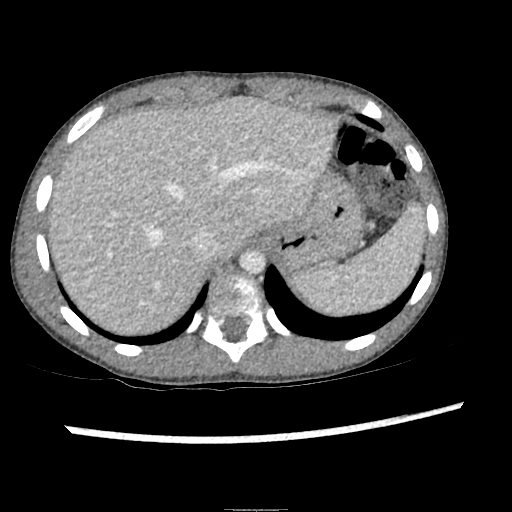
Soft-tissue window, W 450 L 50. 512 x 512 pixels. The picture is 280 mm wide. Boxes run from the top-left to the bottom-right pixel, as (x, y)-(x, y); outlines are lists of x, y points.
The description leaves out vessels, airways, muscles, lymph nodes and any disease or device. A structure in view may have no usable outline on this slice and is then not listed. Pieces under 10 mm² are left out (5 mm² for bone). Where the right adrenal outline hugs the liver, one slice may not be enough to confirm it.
CT, axial slice, boy aged 10, contrast-enhanced.
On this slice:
Spinal canal at outline (229, 316) (240, 317) (246, 323) (246, 328) (244, 332) (239, 338) (235, 340) (229, 340) (224, 331) (224, 323). Right lung: outline (204, 288) (206, 292) (203, 302) (193, 312) (193, 316) (189, 324) (178, 335) (166, 341) (138, 345) (135, 343) (122, 342) (120, 340) (108, 336) (105, 333) (108, 333) (115, 337) (135, 338) (137, 336) (151, 336) (153, 334) (158, 334) (163, 330) (167, 330) (171, 326) (173, 326) (192, 307) (198, 295). Left lung at outline (271, 266) (279, 273) (289, 291) (306, 308) (328, 318) (347, 318) (377, 312) (397, 300) (418, 274) (419, 276) (403, 306) (380, 327) (348, 339) (321, 339) (295, 333) (278, 318) (264, 291) (266, 271); (359, 116)-(379, 128). Liver: outline (240, 96) (299, 110) (324, 112) (337, 119) (335, 137) (304, 213) (295, 219) (259, 229) (230, 259) (218, 255) (218, 236) (214, 231) (196, 230) (189, 238) (190, 258) (196, 262) (209, 260) (210, 264) (185, 311) (166, 327) (151, 333) (123, 334) (101, 326) (74, 301) (52, 255) (50, 202) (64, 163) (85, 138) (120, 116) (140, 111) (191, 110). Spleen: outline (413, 201) (420, 202) (423, 207) (424, 237) (416, 269) (397, 296) (377, 309) (346, 315) (322, 313) (303, 299) (294, 284) (294, 272) (352, 259) (380, 239). Stomach at outline (330, 169) (342, 176) (359, 197) (363, 214) (361, 237) (357, 245) (340, 258) (295, 268) (285, 267) (256, 242) (255, 235) (268, 227) (301, 218) (310, 205) (319, 177). The large intestine is at outline (343, 119) (385, 137) (398, 149) (407, 163) (417, 184) (419, 196) (411, 199) (397, 218) (384, 216) (371, 209) (353, 183) (336, 167) (333, 150). Bones: outline (48, 175) (52, 181) (52, 190) (50, 197) (44, 208) (41, 211) (39, 211) (36, 206) (36, 194) (40, 183); outline (39, 234) (43, 237) (48, 250) (49, 264) (47, 270) (45, 270) (42, 267) (37, 254) (36, 238); outline (63, 306) (71, 310) (83, 322) (88, 329) (87, 335) (80, 333) (66, 321) (60, 311) (60, 308); outline (100, 106) (103, 108) (103, 110) (94, 124) (78, 138) (71, 142) (68, 142) (67, 137) (74, 124) (88, 112); (115, 344)-(141, 356); (187, 313)-(201, 332); outline (239, 280) (250, 284) (255, 290) (254, 295) (258, 300) (257, 309) (261, 312) (266, 335) (261, 341) (247, 348) (235, 362) (224, 350) (207, 341) (203, 337) (203, 334) (208, 319) (211, 316) (217, 322) (223, 320) (218, 326) (222, 333) (223, 340) (230, 343) (237, 343) (247, 339) (246, 332) (252, 318) (242, 310) (238, 310) (238, 300) (242, 297) (242, 292) (238, 287) (235, 288) (234, 286); (266, 308)-(289, 335); (345, 334)-(375, 350); (362, 101)-(381, 118); (405, 145)-(422, 171); outline (427, 272) (431, 274) (430, 284) (423, 295) (415, 303) (410, 303) (410, 300) (418, 282) (422, 276); (426, 204)-(438, 234). The skin surface is at outline (180, 71) (297, 72) (344, 81) (378, 97) (418, 139) (433, 166) (445, 201) (445, 264) (437, 290) (423, 314) (380, 357) (351, 371) (299, 382) (159, 385) (121, 377) (95, 365) (56, 341) (26, 309) (12, 279) (11, 242) (24, 188) (43, 150) (71, 116) (105, 91) (139, 78).